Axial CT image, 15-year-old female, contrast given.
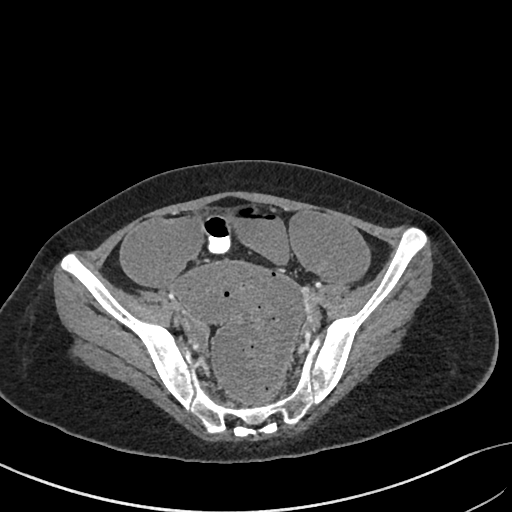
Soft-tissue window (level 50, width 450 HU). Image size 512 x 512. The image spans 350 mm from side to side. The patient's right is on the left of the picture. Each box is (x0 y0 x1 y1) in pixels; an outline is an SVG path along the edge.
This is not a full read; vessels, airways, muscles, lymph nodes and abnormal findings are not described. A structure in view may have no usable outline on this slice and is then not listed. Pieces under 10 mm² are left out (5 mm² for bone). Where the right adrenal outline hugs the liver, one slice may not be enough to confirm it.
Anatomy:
[{"structure": "small bowel", "location": ["(199 211 230 254)"], "area": "area 4.9 cm²"},
{"structure": "large bowel", "location": ["outline M185 214H192L200 221L204 234L198 254L184 267L186 272L200 264L238 260L275 270L295 281L302 289L306 315L297 331L286 378L250 403L232 400L216 381L210 343L217 326L194 316L168 289L138 283L120 263V247L128 231L150 218Z", "outline M240 204H251L265 212L275 213L287 227L292 216L300 211H316L343 220L357 230L369 249L367 271L355 281L336 283L324 281L293 254L283 265L274 263L236 237L228 209Z"], "area": "area 113.1 cm²"},
{"structure": "rectum", "location": ["outline M279 385H281L280 390L270 401L263 405L254 404Z"]},
{"structure": "gonads", "location": ["outline M185 313H188L209 328L207 345L205 349L202 351L197 350L198 344L196 342H191L188 340V335L182 322V317Z", "(311 305 321 320)"], "area": "area 3.5 cm²"},
{"structure": "bone", "location": ["outline M411 228L425 235L424 244L411 257L387 295L359 325L341 376L325 397L317 403L312 401L294 423H287L280 411L266 417L252 414L247 420L226 412L223 415L225 428L218 432H210L200 418L166 387L141 338L107 311L61 265L63 259L72 254L128 313L142 322L166 329L186 369L194 374L199 388L215 404L234 410L251 409L275 404L295 391L310 348L317 340L319 344L309 368L311 396L315 395L313 371L328 328L335 320L353 316L362 309L380 285L402 236Z with a hole M191 379L196 387V397L193 401L191 400L193 393Z", "(234 426 255 436)", "(261 423 276 433)"]},
{"structure": "body surface (skin)", "location": ["outline M232 160L286 162L329 172L394 198L439 224L479 279L497 326V357L489 377L479 390L457 405L366 441L299 457L247 463H198L118 451L38 421L2 400L0 306L44 244L70 222L142 180L177 168Z"]}]